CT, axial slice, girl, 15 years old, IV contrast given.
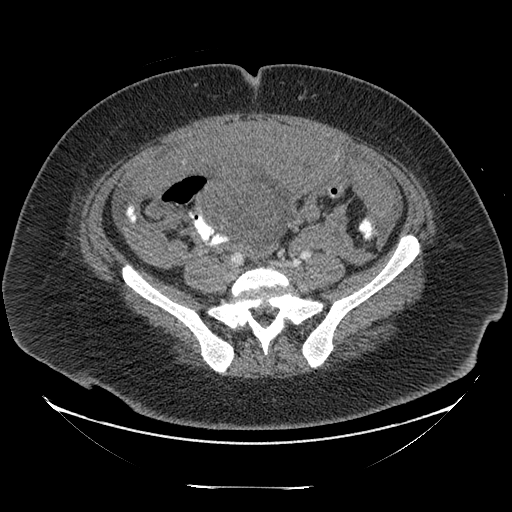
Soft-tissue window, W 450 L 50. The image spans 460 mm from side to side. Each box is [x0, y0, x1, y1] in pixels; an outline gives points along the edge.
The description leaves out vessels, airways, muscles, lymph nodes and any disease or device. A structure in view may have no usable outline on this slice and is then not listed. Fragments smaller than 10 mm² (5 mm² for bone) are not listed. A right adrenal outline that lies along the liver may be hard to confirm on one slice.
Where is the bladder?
Outline 249,168 263,170 272,176 281,194 281,202 276,210 276,243 270,249 259,253 243,251 230,241 208,218 205,207 209,192 224,175 234,170.
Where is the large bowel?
At [124, 202, 138, 224]; [326, 184, 342, 199]; [357, 218, 375, 241].
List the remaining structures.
Small bowel: outline 193,173 204,174 207,178 207,184 200,196 202,212 215,231 225,240 222,245 209,244 198,234 193,223 192,211 189,208 166,203 159,196 167,186 183,176
Bone: outline 127,265 171,301 193,310 215,336 232,347 232,360 223,372 217,371 205,360 197,337 187,325 164,308 142,296 125,281 123,268; outline 288,293 303,300 317,302 322,307 319,311 298,324 286,317 283,321 283,327 270,341 268,352 265,354 260,340 247,321 243,325 239,324 233,328 209,313 209,310 212,308 219,307 225,303 233,304 243,299 252,300 260,298 261,303 256,307 250,307 248,310 252,317 263,328 266,328 276,318 280,310 278,307 271,305 268,299; outline 259,268 272,269 279,272 286,277 288,280 288,284 286,286 276,284 275,286 269,287 261,285 255,290 252,288 249,290 244,290 237,296 235,296 232,292 232,287 237,279 244,273; outline 409,235 413,236 418,242 419,251 417,255 388,283 344,315 334,330 332,349 327,357 319,365 311,366 303,353 304,343 326,317 333,303 358,291 375,278 394,254 401,238
Body surface (skin): outline 203,64 233,64 249,72 272,64 304,64 343,72 394,94 439,133 468,175 488,213 502,248 509,278 504,310 483,335 475,363 465,376 415,401 344,423 263,434 210,433 143,417 111,393 67,379 18,345 2,297 1,274 21,208 47,156 86,111 112,93 156,74